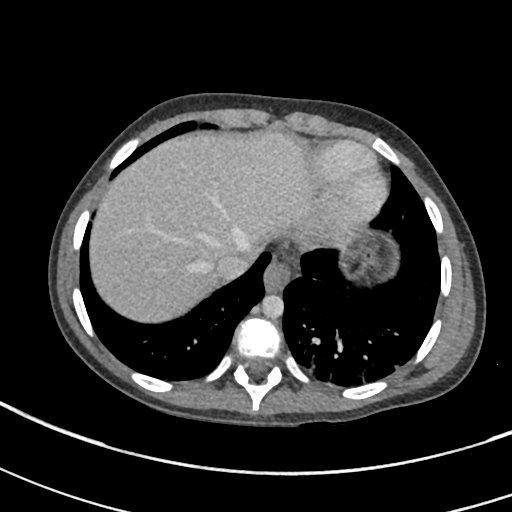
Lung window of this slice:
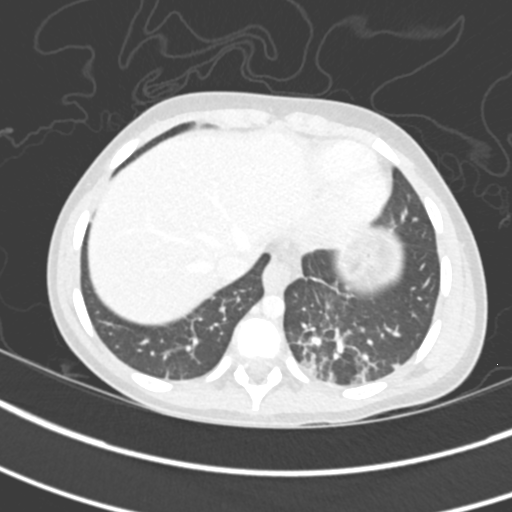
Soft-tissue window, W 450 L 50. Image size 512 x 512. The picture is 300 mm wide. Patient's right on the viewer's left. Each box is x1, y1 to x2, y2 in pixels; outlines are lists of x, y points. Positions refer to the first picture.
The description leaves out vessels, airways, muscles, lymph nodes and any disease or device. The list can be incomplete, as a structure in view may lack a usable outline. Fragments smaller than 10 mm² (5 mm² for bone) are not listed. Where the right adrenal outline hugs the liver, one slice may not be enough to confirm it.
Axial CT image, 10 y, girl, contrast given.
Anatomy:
- Right lung: outline [85, 243, 89, 278, 95, 293, 110, 310, 130, 322, 154, 326, 184, 318, 207, 298, 212, 298, 217, 290, 243, 276, 267, 253, 269, 261, 261, 274, 263, 296, 237, 322, 225, 352, 210, 371, 190, 379, 169, 379, 167, 375, 155, 377, 121, 361, 98, 336, 80, 288, 80, 253] with a hole [193, 337, 198, 342, 188, 351, 185, 347, 191, 344]; outline [184, 123, 192, 123, 193, 126, 186, 131, 183, 131, 172, 137, 168, 137, 160, 141, 156, 145, 144, 151, 131, 162, 125, 164, 126, 160, 141, 146, 143, 146, 153, 138, 159, 136, 163, 132]
- Liver: outline [272, 131, 289, 136, 304, 151, 311, 184, 335, 240, 304, 250, 286, 239, 272, 241, 240, 275, 212, 291, 183, 314, 167, 321, 136, 321, 120, 314, 104, 301, 92, 280, 89, 242, 98, 204, 112, 181, 146, 153, 171, 140, 208, 134, 252, 138]
- Spinal canal: x1=245 y1=357 x2=269 y2=379
- Esophagus: x1=263 y1=260 x2=291 y2=294
- Left lung: outline [393, 167, 400, 171, 419, 197, 435, 232, 439, 292, 431, 324, 421, 344, 404, 363, 394, 363, 390, 373, 373, 380, 366, 378, 365, 367, 356, 376, 359, 381, 340, 385, 331, 372, 326, 379, 318, 376, 314, 353, 308, 361, 300, 362, 292, 354, 282, 324, 284, 291, 291, 282, 304, 277, 302, 259, 314, 252, 334, 253, 335, 267, 346, 290, 372, 292, 398, 277, 402, 268, 402, 244, 393, 227, 375, 225, 392, 191] with a hole [336, 328, 344, 338, 344, 351, 335, 360, 333, 336] with a hole [313, 335, 320, 337, 322, 342, 318, 346, 304, 346]
- Heart: outline [332, 137, 350, 138, 365, 144, 377, 153, 389, 172, 388, 193, 377, 212, 365, 224, 341, 239, 335, 236, 328, 223, 307, 157, 308, 148, 313, 142]
- Large intestine: x1=340 y1=234 x2=383 y2=282
- Bones: outline [85, 211, 87, 211, 89, 215, 88, 220, 85, 226, 81, 242, 78, 248, 76, 249, 73, 245, 74, 230, 77, 221]; outline [75, 289, 77, 289, 81, 295, 83, 305, 91, 326, 91, 334, 89, 334, 82, 325, 74, 306, 73, 293]; outline [134, 140, 137, 140, 137, 143, 129, 155, 117, 165, 111, 167, 110, 164, 117, 152, 127, 143]; outline [135, 373, 155, 378, 169, 384, 171, 387, 166, 391, 149, 390, 141, 386, 133, 379, 132, 375]; x1=207 y1=357 x2=230 y2=380; outline [240, 365, 243, 367, 248, 377, 247, 382, 251, 385, 256, 386, 266, 384, 268, 375, 275, 367, 277, 367, 280, 371, 280, 380, 263, 395, 259, 401, 258, 408, 256, 410, 252, 408, 253, 401, 250, 394, 235, 378, 234, 373, 238, 366]; x1=238 y1=318 x2=279 y2=356; x1=286 y1=358 x2=307 y2=381; x1=343 y1=382 x2=385 y2=399; x1=372 y1=138 x2=398 y2=163; outline [438, 320, 440, 322, 440, 330, 433, 345, 419, 361, 416, 361, 419, 349, 430, 329]; outline [426, 198, 428, 198, 435, 204, 440, 213, 442, 219, 442, 230, 440, 232, 437, 231, 430, 218, 425, 204]; x1=441 y1=257 x2=451 y2=295
- Skin surface: outline [205, 92, 325, 100, 356, 106, 388, 120, 420, 148, 457, 204, 475, 243, 483, 274, 486, 303, 483, 339, 472, 367, 458, 384, 422, 403, 383, 411, 349, 423, 312, 423, 292, 427, 235, 425, 189, 419, 152, 409, 104, 380, 72, 349, 54, 316, 48, 288, 50, 247, 66, 202, 103, 151, 142, 114, 166, 100]